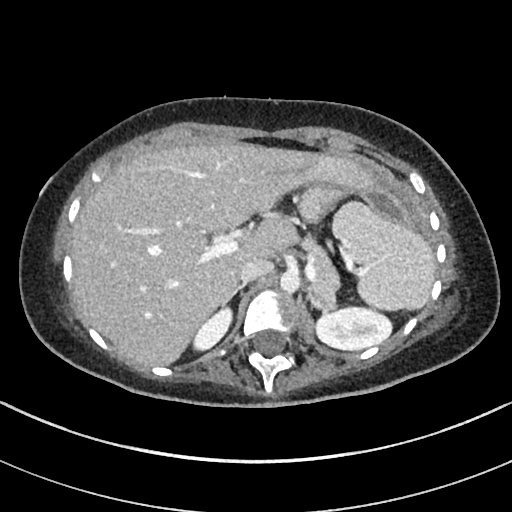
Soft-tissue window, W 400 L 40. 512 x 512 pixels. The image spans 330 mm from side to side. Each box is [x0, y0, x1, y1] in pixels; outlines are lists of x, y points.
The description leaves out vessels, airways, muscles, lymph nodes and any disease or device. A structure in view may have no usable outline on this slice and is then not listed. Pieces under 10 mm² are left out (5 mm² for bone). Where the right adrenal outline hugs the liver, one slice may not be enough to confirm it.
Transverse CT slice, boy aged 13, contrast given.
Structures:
[{"structure": "liver", "location": ["outline 206,146 261,148 342,158 362,167 376,185 358,188 310,179 285,191 271,207 227,228 225,231 229,235 238,238 244,230 254,231 265,219 283,218 292,224 297,234 292,244 268,257 249,260 242,266 237,284 198,326 172,362 164,365 146,363 106,339 81,313 72,271 74,230 91,196 124,165 154,152"]},
{"structure": "right kidney", "location": ["outline 225,307 229,307 231,309 232,316 229,325 223,335 212,346 206,349 196,349 194,347 193,342 197,331 208,319"]},
{"structure": "right adrenal gland", "location": ["outline 242,283 246,284 238,290 225,304 221,305 221,303"]},
{"structure": "spinal canal", "location": ["[252, 330, 285, 355]"]},
{"structure": "stomach", "location": ["[297, 182, 347, 223]"]},
{"structure": "pancreas", "location": ["outline 299,237 313,238 327,253 340,279 340,286 335,292 335,301 323,303 319,302 314,297 312,283 316,273 315,260 308,252 303,249 298,242 297,239"]},
{"structure": "left adrenal gland", "location": ["[308, 293, 335, 309]"]},
{"structure": "left kidney", "location": ["outline 348,307 366,308 387,317 391,323 389,335 372,346 360,349 341,349 323,342 317,335 316,322 326,314"]},
{"structure": "spleen", "location": ["outline 353,201 364,204 385,220 413,230 428,245 434,261 434,276 427,297 419,308 378,309 359,294 357,285 367,269 353,259 333,232 335,213"]},
{"structure": "bones", "location": ["[64, 256, 71, 280]", "[68, 200, 79, 221]", "[90, 329, 106, 348]", "[153, 367, 171, 375]", "[244, 291, 286, 335]", "outline 256,352 266,359 271,359 277,355 281,355 288,361 290,358 293,361 289,367 281,369 275,373 271,382 270,391 266,390 264,384 264,377 262,373 254,365 250,363 249,357", "[361, 347, 377, 358]", "[404, 319, 415, 333]", "[410, 174, 424, 192]", "[430, 212, 439, 229]", "[431, 281, 440, 298]", "[437, 245, 445, 261]"]},
{"structure": "skin surface", "location": ["outline 211,96 348,104 395,120 424,139 469,194 491,244 500,298 495,321 487,334 451,363 386,389 280,407 209,407 146,397 90,375 51,351 35,334 26,317 18,281 22,237 41,189 76,152 122,120 166,102"]}]